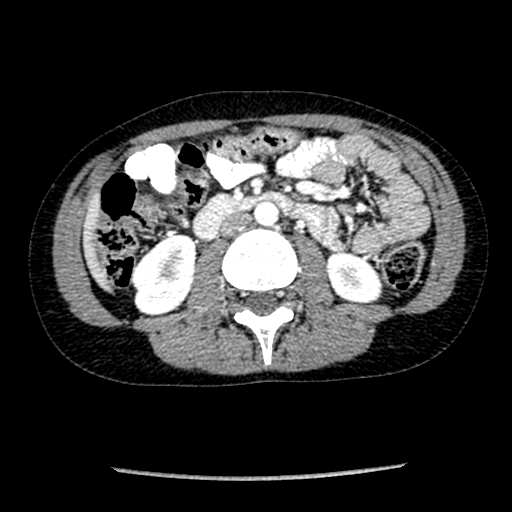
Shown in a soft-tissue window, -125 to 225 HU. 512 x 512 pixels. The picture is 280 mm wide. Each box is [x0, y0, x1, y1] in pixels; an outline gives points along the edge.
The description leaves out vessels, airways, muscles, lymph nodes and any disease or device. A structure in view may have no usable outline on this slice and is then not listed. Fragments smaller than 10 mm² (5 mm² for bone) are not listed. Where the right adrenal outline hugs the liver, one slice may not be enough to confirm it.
Axial CT, male, 12 years old, IV and oral contrast given.
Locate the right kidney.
Outline 175,235 186,236 195,245 191,285 185,297 174,308 163,313 145,313 134,302 136,293 133,283 134,270 153,247.
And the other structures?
Liver: outline 98,191 98,207 92,236 93,248 99,265 111,291 103,288 92,274 86,260 83,244 84,220 88,206 92,198
Large intestine: outline 117,170 130,174 136,181 136,188 140,192 151,194 157,207 153,229 144,232 137,228 134,231 139,245 136,262 129,285 121,290 116,289 109,281 95,243 101,186; outline 255,126 313,132 314,136 284,153 259,154 248,160 230,159 207,150 204,154 208,174 205,200 199,207 187,207 184,222 179,224 165,205 167,199 176,197 177,181 182,173 175,160 178,144 183,140 199,144 210,134 242,136; [380, 241, 427, 291]
Small intestine: [125, 143, 175, 193]; outline 207,153 223,158 233,163 261,162 265,167 265,171 263,173 253,175 241,181 230,189 225,189 208,168 206,164; outline 347,135 363,136 396,157 420,189 429,211 430,224 424,232 378,254 354,251 351,242 362,225 386,221 377,201 383,193 381,179 367,172 358,162 350,165 337,183 288,177 279,174 274,167 280,157 316,137; outline 299,202 322,204 330,206 337,211 340,218 337,238 341,243 344,244 343,249 329,250 322,246 315,240 308,224 304,220 292,217 294,205
Duodenum: outline 266,192 276,192 290,198 293,201 290,212 285,214 273,201 262,199 251,209 233,212 227,215 221,222 217,233 212,239 200,239 194,233 194,220 203,206 212,197 218,194 224,194 239,201 248,196 256,196
Left kidney: [327, 253, 380, 302]
Bones: outline 257,229 276,231 291,246 300,270 286,286 265,290 241,289 226,279 222,263 229,247 242,234; outline 282,306 290,309 293,313 293,316 290,320 282,323 276,329 272,339 271,359 270,362 266,364 262,353 262,347 256,334 247,325 236,321 234,316 237,312 242,312 245,309 249,310 257,316 266,316
Skin surface: outline 223,90 297,90 355,100 413,124 455,158 471,180 483,208 488,259 475,308 460,334 446,349 411,369 375,377 192,387 111,381 76,366 54,346 38,317 28,274 32,226 52,182 81,148 111,128 168,102